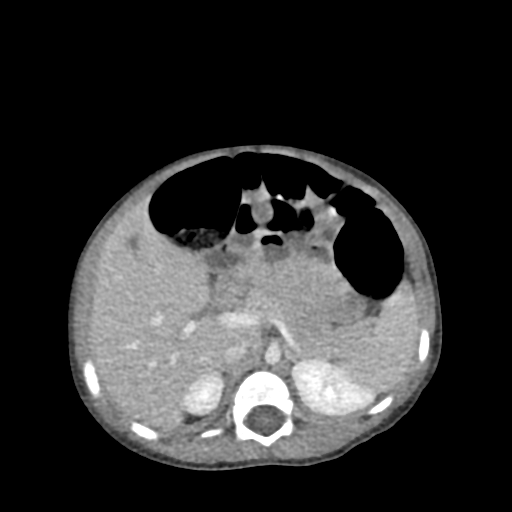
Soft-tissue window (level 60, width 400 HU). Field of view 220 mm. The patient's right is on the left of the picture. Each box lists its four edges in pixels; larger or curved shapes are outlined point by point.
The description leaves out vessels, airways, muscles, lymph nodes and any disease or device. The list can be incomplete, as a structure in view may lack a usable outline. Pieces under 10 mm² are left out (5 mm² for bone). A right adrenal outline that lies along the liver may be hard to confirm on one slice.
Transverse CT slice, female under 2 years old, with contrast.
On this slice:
[{"structure": "spinal canal", "location": ["left=248, top=405, right=282, bottom=434"]},
{"structure": "liver", "location": ["outline (143, 197) (144, 217) (150, 231) (169, 248) (199, 258) (205, 270) (207, 299) (192, 315) (192, 320) (198, 325) (212, 320) (221, 327) (256, 326) (260, 332) (256, 341) (231, 346) (224, 351) (225, 369) (204, 368) (189, 380) (177, 401) (185, 420) (173, 431) (141, 424) (117, 407) (100, 379) (89, 344) (92, 290) (102, 250) (125, 214)"]},
{"structure": "spleen", "location": ["outline (408, 282) (413, 291) (417, 317) (414, 354) (402, 380) (391, 390) (381, 393) (338, 363) (366, 346) (374, 333) (382, 310)"]},
{"structure": "pancreas", "location": ["left=242, top=288, right=285, bottom=320"]},
{"structure": "duodenum", "location": ["left=211, top=275, right=249, bottom=312"]},
{"structure": "small intestine", "location": ["outline (241, 150) (279, 152) (311, 160) (381, 202) (350, 211) (333, 230) (329, 241) (331, 264) (359, 298) (361, 315) (365, 319) (377, 319) (367, 340) (355, 352) (338, 358) (304, 352) (288, 329) (286, 311) (276, 294) (258, 285) (240, 283) (229, 274) (206, 270) (200, 255) (221, 248) (229, 240) (242, 206) (244, 188) (232, 156)"]},
{"structure": "large intestine", "location": ["outline (226, 154) (233, 161) (242, 187) (241, 204) (227, 240) (216, 249) (203, 253) (190, 253) (171, 246) (148, 222) (146, 202) (149, 194) (170, 174)", "outline (367, 206) (378, 206) (386, 212) (399, 234) (406, 256) (403, 283) (372, 318) (363, 315) (362, 300) (336, 269) (331, 251) (332, 237) (341, 222) (351, 212)"]},
{"structure": "right kidney", "location": ["left=180, top=370, right=224, bottom=415"]},
{"structure": "left kidney", "location": ["outline (305, 358) (320, 358) (336, 365) (373, 390) (375, 392) (374, 400) (363, 409) (342, 415) (323, 415) (312, 411) (301, 400) (291, 373) (292, 367)"]},
{"structure": "bones", "location": ["left=84, top=362, right=99, bottom=394", "left=132, top=423, right=156, bottom=439", "left=202, top=430, right=220, bottom=437", "outline (260, 371) (269, 372) (277, 376) (287, 388) (288, 398) (292, 402) (292, 409) (289, 414) (275, 405) (262, 403) (254, 405) (244, 416) (242, 423) (249, 430) (264, 437) (276, 432) (289, 418) (292, 424) (290, 433) (288, 435) (281, 435) (269, 445) (264, 445) (252, 438) (240, 439) (236, 432) (233, 414) (234, 398) (239, 387) (246, 378)", "left=370, top=397, right=391, bottom=413", "left=419, top=330, right=428, bottom=360"]},
{"structure": "skin surface", "location": ["outline (249, 145) (294, 148) (349, 166) (380, 186) (409, 215) (427, 245) (437, 278) (441, 304) (439, 359) (429, 382) (398, 421) (332, 459) (309, 465) (261, 465) (219, 471) (167, 465) (121, 445) (84, 406) (68, 361) (66, 310) (70, 282) (90, 234) (131, 188) (187, 156)"]}]